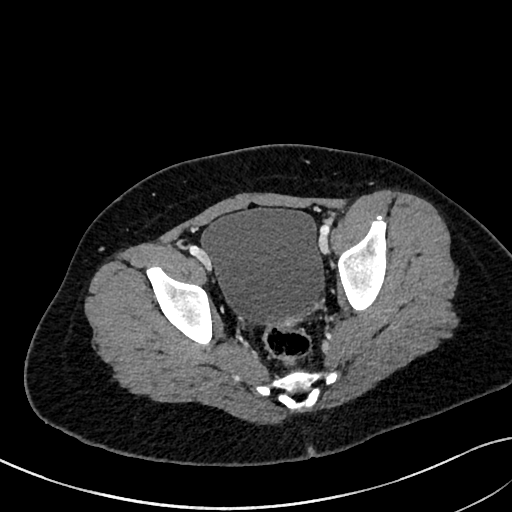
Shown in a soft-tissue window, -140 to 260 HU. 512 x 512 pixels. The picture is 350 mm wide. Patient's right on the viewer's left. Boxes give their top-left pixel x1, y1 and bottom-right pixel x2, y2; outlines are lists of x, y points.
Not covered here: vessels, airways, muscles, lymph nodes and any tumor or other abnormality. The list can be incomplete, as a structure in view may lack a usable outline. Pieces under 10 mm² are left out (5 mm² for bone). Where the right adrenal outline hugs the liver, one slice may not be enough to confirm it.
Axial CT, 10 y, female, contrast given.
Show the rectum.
Outline [273, 326, 301, 330, 308, 335, 311, 340, 310, 350, 299, 361, 294, 363, 284, 363, 272, 356, 264, 345, 263, 335, 265, 330]; 6.6 cm².
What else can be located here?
Urinary bladder: outline [266, 207, 297, 210, 315, 221, 315, 243, 324, 271, 324, 295, 320, 305, 297, 317, 272, 323, 252, 321, 233, 309, 222, 291, 201, 239, 210, 224, 227, 214]; 52.5 cm²
Uterus and cervix: x1=280 y1=318 x2=303 y2=325
Bones: outline [151, 267, 159, 267, 172, 279, 196, 285, 205, 292, 212, 321, 211, 338, 206, 344, 201, 344, 188, 337, 166, 317, 146, 272]; x1=257 y1=387 x2=269 y2=395; outline [297, 372, 307, 374, 330, 372, 334, 373, 336, 377, 335, 380, 330, 383, 327, 383, 324, 379, 317, 378, 312, 381, 310, 384, 311, 386, 314, 389, 318, 390, 318, 394, 315, 401, 310, 406, 304, 404, 299, 407, 290, 408, 279, 399, 279, 397, 284, 394, 286, 388, 276, 386, 273, 383, 276, 380, 282, 379, 290, 374] with a hole [301, 388, 309, 391, 310, 394, 304, 402, 297, 404, 290, 397, 295, 391]; outline [378, 216, 381, 216, 381, 220, 385, 223, 386, 266, 384, 277, 374, 300, 366, 308, 357, 310, 347, 298, 339, 274, 338, 261, 345, 251, 359, 243, 367, 235, 372, 222, 376, 221]
Skin surface: outline [267, 144, 321, 146, 370, 154, 395, 162, 461, 206, 510, 249, 511, 384, 433, 417, 374, 437, 337, 455, 245, 469, 184, 467, 129, 459, 86, 445, 41, 419, 32, 408, 24, 386, 26, 355, 38, 323, 56, 294, 82, 236, 94, 219, 130, 187, 163, 168, 194, 158]